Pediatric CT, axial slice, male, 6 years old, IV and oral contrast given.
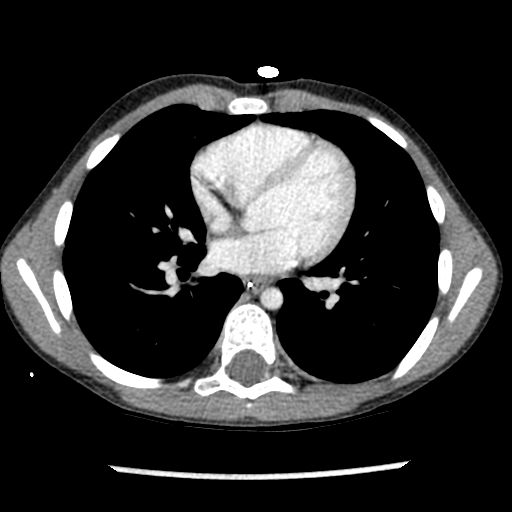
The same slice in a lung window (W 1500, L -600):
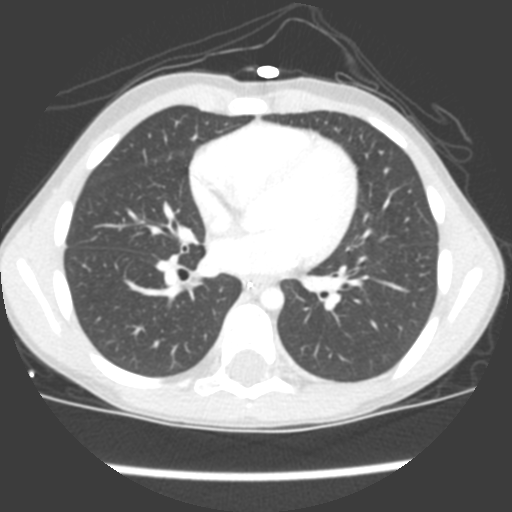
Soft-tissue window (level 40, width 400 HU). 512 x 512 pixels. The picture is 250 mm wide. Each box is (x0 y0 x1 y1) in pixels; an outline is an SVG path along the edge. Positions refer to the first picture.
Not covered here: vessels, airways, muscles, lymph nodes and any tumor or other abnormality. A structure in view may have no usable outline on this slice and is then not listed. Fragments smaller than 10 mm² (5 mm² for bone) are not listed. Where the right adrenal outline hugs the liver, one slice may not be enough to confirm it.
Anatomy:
Right lung: outline M178 104L194 106L203 112L249 118L244 125L200 145L189 162V189L205 229V254L197 266L187 271L186 279H181L178 270L183 266L178 262V254L174 253L155 265L163 274L164 287L153 289L132 281L126 283L146 296H166L170 300L186 289L193 299L192 289L201 284L203 278L228 274L241 283V292L227 310L217 338L197 363L174 375L149 377L109 361L87 337L74 310L64 270V251L74 207L90 173L137 124Z with a hole M164 202L174 212L172 226L176 228L179 224L190 228L198 244L182 246L170 232L163 213Z. The heart is at outline M257 120L327 139L346 155L353 169L354 202L337 245L322 260L296 273L237 274L220 264L207 248V227L191 183L192 162L201 147Z. Vertebral canal: (229 352 265 385). Esophagus at (242 278 263 299). Left lung: outline M315 110L341 112L364 120L410 158L421 179L439 236L437 292L423 328L390 369L360 381H335L307 371L284 348L276 326L284 305V292L280 288L283 280H298L305 289L317 295L327 310H332L340 300L339 290L344 284L360 286L367 277L350 279L344 265L335 275L310 273L334 251L348 229L358 194L356 166L340 145L317 131L281 125L263 117Z. The bone is at outline M20 259H22L26 263L33 273L38 287L48 303L54 319L60 328L59 331L56 332L53 330L41 304L21 276L17 265V262Z; (53 272 71 317); (54 202 71 244); outline M114 136H117L118 138L109 151L100 161L95 165L89 167L87 161L93 150L100 143Z; outline M93 356L100 357L110 364L126 372L144 378L152 379L155 381V384L151 387L137 388L118 383L105 375L96 366L92 360Z; outline M247 304L256 306L261 309L269 320L272 334L271 340L274 348V359L272 362L269 363L266 361L261 354L258 353L254 349L244 348L236 352L232 356L231 359L222 367L223 372L228 378L246 388L251 387L254 384L264 382L274 377H277L283 382L288 384L291 387V390L287 392L278 390L268 391L255 398L249 397L240 398L234 393L224 389H219L207 395H202L198 393L194 388L196 382L200 379L213 376L223 366L222 364V343L224 340L225 324L229 315L237 307Z; (230 98 266 113); outline M371 118L379 120L392 128L404 139L406 144L402 146L397 143L374 125L370 120Z; outline M433 319L437 320L436 329L424 352L405 373L397 377L395 374L403 359L412 348L426 326Z; (428 187 444 221); (438 250 452 292); outline M474 268L480 269L481 277L456 316L451 320L449 318V315L460 293V289L467 274Z. The body surface (skin) is at outline M185 73L218 75L239 83L281 84L296 79H313L348 86L387 105L419 134L483 224L497 250L502 268L501 288L495 307L479 336L460 359L409 395L355 417L277 427L220 429L126 411L49 365L26 344L1 301V238L91 124L110 105L146 82Z.